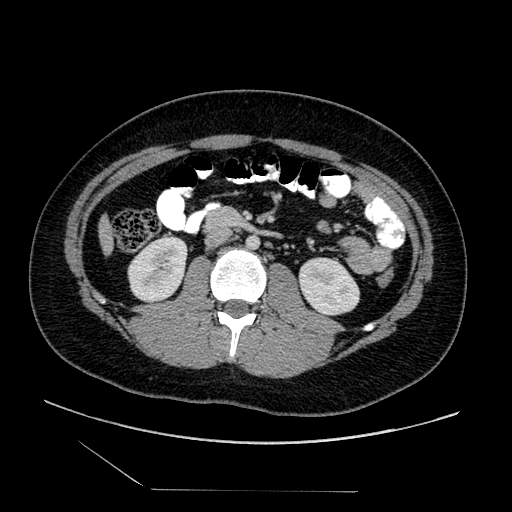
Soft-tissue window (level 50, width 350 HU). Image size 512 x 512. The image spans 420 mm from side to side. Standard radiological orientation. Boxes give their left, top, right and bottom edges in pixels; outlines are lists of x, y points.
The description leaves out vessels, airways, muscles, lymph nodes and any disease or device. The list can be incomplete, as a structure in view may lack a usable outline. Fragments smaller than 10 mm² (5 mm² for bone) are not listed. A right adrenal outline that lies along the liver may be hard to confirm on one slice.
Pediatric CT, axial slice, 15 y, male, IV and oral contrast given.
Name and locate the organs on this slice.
Spinal canal: left=225, top=299, right=248, bottom=317
Liver: left=98, top=213, right=113, bottom=257
Duodenum: outline (225, 206) (228, 206) (233, 209) (246, 222) (266, 230) (283, 234) (284, 237) (275, 238) (261, 235) (247, 231) (239, 226) (213, 227) (202, 233) (203, 220) (205, 214) (212, 210) (221, 210)
Small intestine: outline (193, 153) (208, 156) (215, 164) (215, 168) (205, 181) (199, 180) (197, 182) (191, 198) (187, 197) (185, 199) (185, 216) (188, 217) (191, 212) (200, 209) (212, 200) (219, 199) (221, 204) (207, 209) (201, 217) (198, 230) (194, 234) (189, 234) (172, 229) (163, 223) (157, 210) (157, 201) (165, 189) (163, 179) (168, 170); outline (268, 151) (294, 154) (325, 168) (340, 168) (366, 180) (394, 208) (406, 230) (406, 239) (394, 254) (393, 262) (378, 272) (368, 274) (356, 273) (345, 262) (338, 243) (341, 238) (357, 236) (372, 246) (378, 242) (376, 227) (363, 213) (366, 205) (358, 199) (345, 198) (326, 209) (318, 200) (274, 181) (238, 185) (223, 178) (222, 165) (229, 155) (261, 161)
Large intestine: left=112, top=206, right=161, bottom=254; left=376, top=266, right=395, bottom=290
Right kidney: outline (167, 236) (177, 237) (187, 246) (183, 277) (178, 287) (166, 298) (155, 302) (144, 301) (132, 292) (128, 273) (129, 266) (135, 256) (148, 244) (158, 238)
Left kidney: outline (320, 257) (332, 258) (339, 262) (357, 285) (359, 296) (356, 304) (350, 310) (337, 314) (321, 314) (311, 306) (303, 293) (299, 282) (300, 270) (309, 259)
Skeleton: left=210, top=250, right=265, bottom=302; outline (218, 312) (226, 313) (229, 316) (236, 319) (252, 313) (255, 315) (254, 320) (251, 324) (245, 325) (240, 330) (237, 338) (235, 352) (233, 355) (230, 355) (232, 332) (227, 325) (220, 323); left=365, top=324, right=372, bottom=329
Outer skin contour: outline (238, 89) (277, 90) (313, 96) (347, 106) (377, 120) (405, 139) (425, 159) (449, 197) (459, 221) (467, 258) (467, 287) (459, 328) (448, 351) (432, 371) (380, 403) (337, 417) (294, 418) (222, 402) (188, 403) (139, 397) (69, 365) (50, 347) (38, 327) (28, 287) (30, 250) (40, 214) (66, 173) (105, 135) (145, 110) (191, 94)